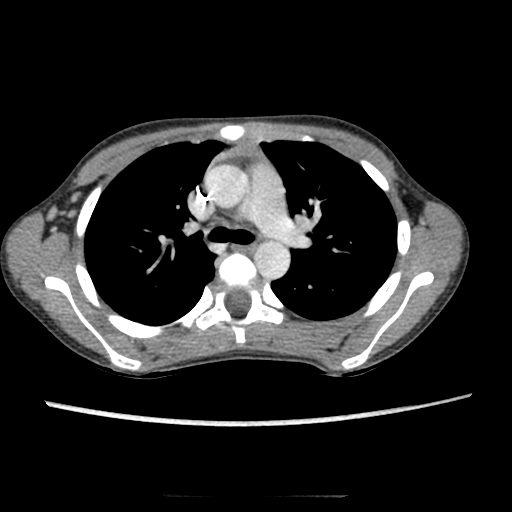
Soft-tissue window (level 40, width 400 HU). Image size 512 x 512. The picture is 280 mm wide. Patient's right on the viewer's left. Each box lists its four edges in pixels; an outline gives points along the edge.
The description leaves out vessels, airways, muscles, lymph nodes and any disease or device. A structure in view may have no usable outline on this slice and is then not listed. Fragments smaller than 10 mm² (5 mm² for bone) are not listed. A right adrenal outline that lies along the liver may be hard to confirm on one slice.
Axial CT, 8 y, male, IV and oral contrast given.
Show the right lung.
Outline (209, 140) (220, 142) (222, 147) (210, 159) (200, 181) (187, 193) (185, 205) (188, 215) (179, 229) (185, 238) (197, 233) (214, 255) (213, 276) (204, 285) (195, 304) (180, 317) (161, 325) (130, 319) (105, 301) (88, 270) (84, 245) (94, 209) (111, 182) (141, 156) (171, 144) (201, 144) with a hole (159, 233) (174, 238) (176, 257) (171, 262) (167, 252) (145, 277) (144, 270) (159, 253); 49.2 cm².
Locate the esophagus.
At left=230, top=245, right=249, bottom=252.
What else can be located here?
- Spinal canal: left=225, top=291, right=251, bottom=316
- Left lung: outline (277, 141) (316, 142) (354, 162) (381, 189) (393, 211) (396, 248) (389, 272) (374, 293) (346, 315) (332, 319) (305, 317) (285, 305) (272, 288) (273, 282) (290, 269) (292, 252) (312, 246) (314, 229) (322, 217) (321, 205) (327, 199) (320, 199) (314, 192) (307, 199) (312, 208) (310, 212) (303, 207) (293, 214) (290, 212) (282, 176) (262, 148) (264, 143) with a hole (332, 246) (348, 249) (351, 254) (335, 254) (330, 249); 45.2 cm²
- Bones: outline (48, 276) (57, 277) (63, 280) (68, 285) (75, 306) (83, 317) (116, 353) (130, 359) (137, 360) (140, 364) (136, 369) (122, 367) (116, 365) (112, 361) (109, 353) (101, 341) (82, 322) (67, 297) (59, 290) (46, 287) (45, 279); outline (79, 265) (87, 272) (91, 280) (98, 303) (97, 305) (92, 303) (83, 292) (76, 273) (76, 268); outline (97, 189) (99, 189) (99, 195) (85, 228) (79, 234) (77, 232) (77, 222) (80, 212) (86, 200); outline (112, 316) (119, 316) (132, 322) (155, 328) (157, 332) (155, 335) (151, 337) (133, 337) (118, 329) (110, 320); outline (206, 287) (210, 291) (212, 299) (210, 305) (204, 310) (206, 312) (210, 310) (215, 305) (216, 295) (222, 293) (223, 304) (229, 314) (229, 319) (219, 320) (217, 323) (212, 324) (203, 330) (197, 326) (195, 319) (193, 320) (190, 326) (185, 325) (181, 320) (179, 320) (197, 304) (202, 297) (204, 289); left=219, top=253, right=255, bottom=285; left=221, top=126, right=243, bottom=139; left=234, top=328, right=245, bottom=342; outline (253, 290) (255, 290) (259, 294) (261, 302) (264, 305) (274, 309) (282, 315) (282, 319) (279, 323) (261, 320) (244, 322) (251, 307) (251, 292); left=262, top=283, right=281, bottom=307; outline (427, 271) (432, 274) (432, 281) (426, 285) (421, 285) (417, 287) (411, 293) (401, 313) (381, 333) (371, 347) (365, 360) (362, 363) (352, 367) (344, 367) (342, 364) (343, 361) (348, 358) (359, 355) (364, 351) (371, 344) (379, 329) (398, 310) (406, 296) (411, 281) (418, 274); left=362, top=161, right=388, bottom=189; outline (396, 273) (399, 274) (399, 280) (392, 294) (378, 310) (372, 314) (367, 314) (367, 311) (370, 307) (372, 300) (378, 290) (388, 278); left=398, top=221, right=410, bottom=253
- Skin surface: outline (288, 114) (329, 116) (368, 131) (389, 148) (415, 180) (450, 206) (465, 226) (467, 262) (453, 295) (413, 341) (380, 365) (344, 375) (331, 375) (294, 362) (237, 360) (128, 377) (92, 365) (66, 347) (1, 281) (1, 234) (51, 193) (81, 158) (105, 138) (130, 126) (159, 119)